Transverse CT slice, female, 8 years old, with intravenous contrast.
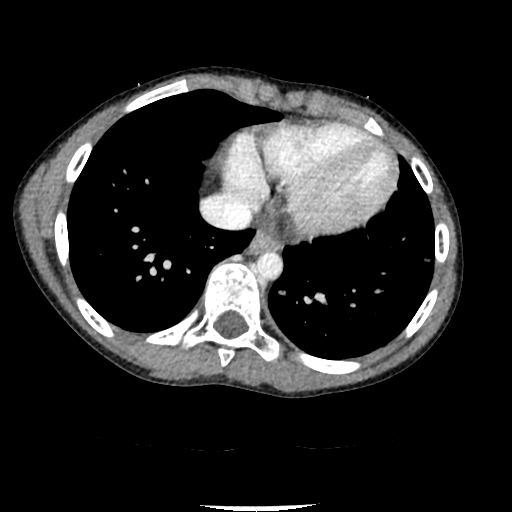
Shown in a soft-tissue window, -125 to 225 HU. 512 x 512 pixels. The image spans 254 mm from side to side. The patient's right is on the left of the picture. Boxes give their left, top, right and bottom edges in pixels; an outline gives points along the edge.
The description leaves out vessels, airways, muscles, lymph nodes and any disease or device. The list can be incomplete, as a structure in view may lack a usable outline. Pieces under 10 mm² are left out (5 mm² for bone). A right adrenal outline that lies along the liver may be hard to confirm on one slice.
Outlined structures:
[{"structure": "spinal canal", "location": ["outline (226, 310) (233, 310) (239, 312) (243, 315) (246, 320) (246, 328) (243, 333) (233, 338) (224, 337) (214, 327) (215, 317) (219, 313)"]},
{"structure": "right lung", "location": ["outline (195, 90) (214, 90) (242, 104) (279, 115) (277, 119) (242, 125) (230, 131) (208, 155) (199, 159) (201, 172) (195, 192) (200, 218) (218, 230) (251, 230) (253, 234) (240, 251) (230, 253) (212, 265) (193, 306) (176, 323) (154, 331) (125, 329) (99, 313) (76, 282) (68, 238) (70, 197) (94, 147) (119, 120) (153, 102) with a hole (149, 251) (157, 252) (154, 264) (158, 274) (154, 277) (147, 273) (149, 264) (140, 261) with a hole (167, 257) (172, 261) (172, 268) (166, 272) (161, 263)"]},
{"structure": "left lung", "location": ["outline (401, 160) (421, 187) (433, 220) (433, 256) (421, 259) (433, 267) (425, 295) (407, 324) (383, 345) (360, 355) (337, 359) (313, 355) (299, 347) (281, 329) (268, 303) (268, 295) (284, 271) (284, 250) (304, 242) (310, 246) (319, 238) (338, 239) (356, 232) (363, 233) (369, 240) (369, 222) (386, 211) (398, 190) with a hole (316, 291) (326, 295) (326, 306) (318, 302) (307, 306) (301, 299) (305, 293) (312, 295)"]},
{"structure": "heart", "location": ["outline (285, 119) (334, 120) (386, 141) (397, 156) (398, 179) (384, 205) (359, 225) (294, 242) (286, 242) (260, 227) (230, 230) (207, 222) (199, 208) (200, 187) (222, 143) (241, 128)"]},
{"structure": "esophagus", "location": ["outline (260, 232) (269, 234) (279, 240) (282, 245) (281, 251) (266, 251) (258, 254) (249, 253) (247, 250) (253, 237)"]},
{"structure": "bones", "location": ["outline (60, 213) (63, 214) (65, 217) (68, 244) (67, 257) (65, 263) (63, 264) (58, 255) (54, 234) (55, 221) (58, 214)", "outline (85, 144) (89, 144) (91, 148) (87, 159) (76, 178) (73, 181) (69, 181) (66, 178) (66, 172) (70, 160) (76, 151)", "outline (79, 299) (86, 302) (104, 319) (110, 327) (112, 335) (106, 336) (100, 333) (86, 320) (78, 307) (77, 301)", "outline (182, 80) (185, 80) (187, 88) (186, 91) (181, 91) (178, 93) (173, 93) (161, 97) (131, 110) (126, 109) (134, 100) (140, 96) (158, 88)", "outline (195, 312) (197, 313) (195, 318) (175, 344) (156, 344) (149, 342) (147, 340) (151, 335) (177, 325)", "outline (223, 264) (241, 264) (254, 275) (259, 299) (260, 327) (278, 344) (278, 354) (273, 359) (264, 359) (256, 350) (247, 346) (231, 346) (213, 340) (203, 340) (192, 345) (184, 342) (186, 334) (204, 318) (205, 295) (209, 281) (215, 270) with a hole (230, 308) (243, 315) (249, 329) (240, 336) (227, 340) (212, 327) (212, 324) (221, 312)", "left=218, top=349, right=233, bottom=365", "outline (302, 354) (306, 354) (309, 356) (325, 360) (355, 362) (358, 364) (358, 366) (353, 371) (341, 374) (321, 372) (306, 365) (301, 358)", "left=365, top=118, right=381, bottom=135", "outline (434, 290) (437, 293) (433, 307) (423, 323) (409, 336) (406, 331) (408, 325) (426, 297)", "outline (413, 158) (418, 159) (425, 166) (430, 175) (432, 181) (432, 189) (429, 192) (427, 192) (423, 188) (414, 173) (412, 168)", "outline (440, 224) (443, 224) (447, 228) (449, 235) (448, 252) (443, 261) (439, 261) (435, 253) (435, 232) (437, 226)"]},
{"structure": "skin surface", "location": ["outline (210, 66) (242, 68) (285, 80) (332, 86) (364, 96) (394, 116) (419, 142) (437, 168) (449, 190) (459, 221) (463, 255) (461, 288) (453, 313) (441, 334) (423, 355) (399, 373) (364, 387) (311, 397) (279, 397) (224, 385) (155, 383) (132, 375) (93, 349) (66, 323) (36, 284) (20, 251) (13, 221) (15, 195) (32, 163) (62, 132) (108, 99) (174, 72)"]}]